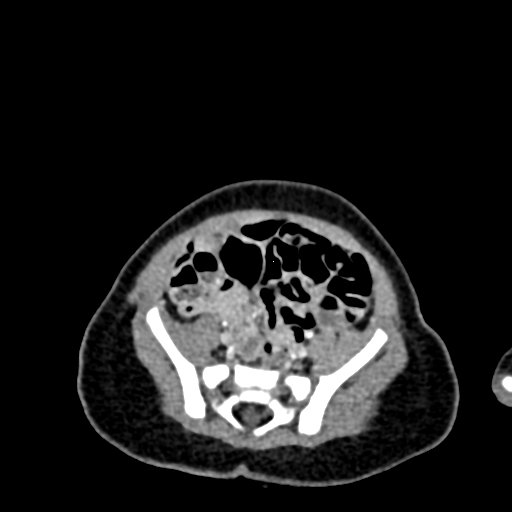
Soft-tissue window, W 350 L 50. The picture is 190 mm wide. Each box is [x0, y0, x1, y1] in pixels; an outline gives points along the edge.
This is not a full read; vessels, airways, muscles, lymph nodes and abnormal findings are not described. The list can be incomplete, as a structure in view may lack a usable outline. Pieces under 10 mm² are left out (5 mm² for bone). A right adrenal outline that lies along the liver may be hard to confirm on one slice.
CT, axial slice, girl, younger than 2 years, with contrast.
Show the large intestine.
Outline 216,226 225,226 262,247 261,277 250,291 220,268 220,280 210,307 195,316 179,315 166,293 170,266 188,239 200,236 202,232.
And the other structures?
- Small intestine: outline 269,217 288,218 349,250 362,252 369,262 373,278 373,296 366,314 342,329 318,329 305,346 308,358 292,370 239,359 220,318 208,312 223,274 249,293 260,283 265,269 264,246 237,229 247,222
- Bones: outline 154,307 157,308 163,327 177,350 194,367 198,380 199,392 205,405 204,415 202,417 192,417 185,410 182,383 176,366 154,335 146,319 148,312; [203, 364, 228, 388]; outline 236,365 253,369 276,371 278,373 269,399 271,401 276,400 288,411 292,410 293,414 290,420 285,423 280,423 257,435 254,431 270,422 274,417 274,411 267,403 242,399 234,403 231,407 231,415 240,427 233,425 216,409 236,393 234,368; [286, 376, 310, 400]; outline 378,329 386,335 386,340 361,367 344,380 333,392 323,411 319,429 312,434 302,433 298,428 300,414 308,405 319,383 320,377 332,374 347,363 369,342; [504, 378, 510, 389]
- Skin surface: outline 252,178 299,180 324,186 344,196 375,224 401,259 425,316 451,357 459,384 455,420 444,438 427,451 359,481 331,487 295,487 246,477 210,479 150,465 117,449 88,420 78,393 78,354 90,319 124,263 163,221 191,200 224,184; [489, 345, 511, 408]